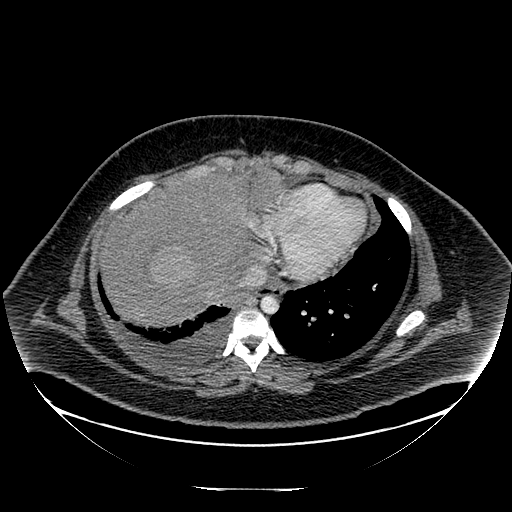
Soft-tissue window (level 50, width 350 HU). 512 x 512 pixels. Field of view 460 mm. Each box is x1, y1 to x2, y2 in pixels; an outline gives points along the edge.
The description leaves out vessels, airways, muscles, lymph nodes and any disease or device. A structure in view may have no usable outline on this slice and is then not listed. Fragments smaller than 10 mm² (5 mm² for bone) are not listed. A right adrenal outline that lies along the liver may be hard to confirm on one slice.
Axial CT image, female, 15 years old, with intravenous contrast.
Anatomy:
Right lung: x1=104 y1=298 x2=109 y2=308; outline [211, 306, 224, 308, 226, 312, 223, 315, 211, 321, 203, 321, 201, 325, 194, 329, 190, 334, 185, 335, 181, 333, 169, 341, 163, 341, 161, 339, 159, 335, 161, 332, 169, 333, 171, 328, 176, 326, 180, 328, 186, 321, 193, 322, 201, 314, 206, 312]
Liver: outline [171, 246, 185, 248, 197, 254, 199, 269, 197, 275, 190, 283, 178, 289, 169, 291, 157, 286, 151, 280, 147, 272, 147, 266, 156, 253, 161, 249]
Vertebral canal: outline [249, 335, 255, 335, 259, 339, 259, 343, 256, 346, 249, 347, 245, 343, 245, 339]
Heart: outline [315, 182, 327, 184, 345, 196, 364, 200, 368, 219, 362, 235, 335, 268, 315, 281, 296, 283, 277, 269, 263, 271, 264, 252, 255, 231, 256, 215, 265, 204, 281, 194]
Left lung: outline [377, 197, 395, 216, 409, 245, 406, 281, 393, 309, 375, 333, 347, 355, 333, 359, 307, 359, 289, 351, 277, 337, 271, 325, 272, 317, 288, 292, 334, 277, 379, 230, 383, 217, 375, 202] with a hole [377, 281, 377, 290, 373, 292, 371, 285] with a hole [329, 307, 335, 311, 331, 316, 328, 313] with a hole [301, 309, 305, 309, 309, 314, 301, 316] with a hole [345, 311, 351, 315, 347, 320, 342, 315] with a hole [311, 315, 315, 315, 317, 320, 309, 328, 306, 323]
Bone: outline [145, 182, 151, 182, 152, 184, 147, 191, 118, 208, 111, 208, 111, 204, 122, 193, 132, 187]; outline [256, 313, 260, 314, 265, 319, 268, 328, 274, 334, 276, 341, 283, 352, 277, 352, 269, 343, 268, 352, 257, 365, 256, 370, 253, 371, 250, 366, 235, 353, 233, 348, 227, 355, 224, 355, 223, 353, 227, 346, 229, 334, 233, 332, 235, 318, 241, 314, 241, 318, 251, 321, 256, 319] with a hole [250, 334, 263, 337, 262, 341, 257, 346, 256, 353, 254, 355, 249, 355, 248, 349, 239, 340, 242, 337]; outline [389, 198, 392, 198, 398, 202, 408, 214, 410, 219, 409, 231, 405, 229, 391, 209, 388, 201]; outline [416, 311, 419, 311, 423, 314, 423, 319, 417, 325, 415, 325, 403, 334, 399, 335, 397, 333, 398, 329, 404, 321, 413, 312]
Body surface (skin): outline [212, 114, 300, 118, 353, 132, 384, 149, 458, 201, 477, 219, 511, 260, 511, 287, 490, 359, 472, 384, 437, 387, 393, 405, 332, 423, 282, 429, 215, 429, 138, 415, 26, 367, 3, 300, 6, 287, 23, 261, 89, 176, 114, 151, 151, 128, 183, 118]